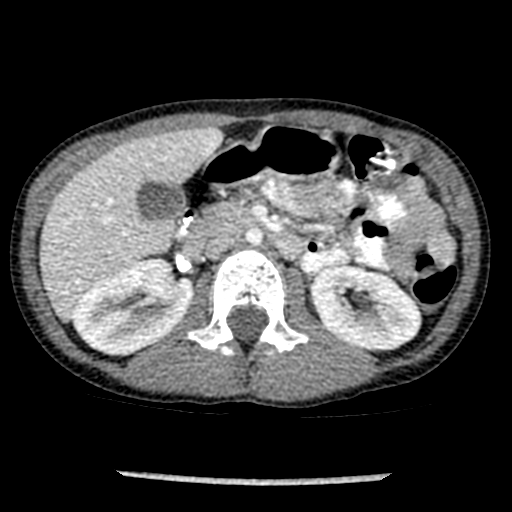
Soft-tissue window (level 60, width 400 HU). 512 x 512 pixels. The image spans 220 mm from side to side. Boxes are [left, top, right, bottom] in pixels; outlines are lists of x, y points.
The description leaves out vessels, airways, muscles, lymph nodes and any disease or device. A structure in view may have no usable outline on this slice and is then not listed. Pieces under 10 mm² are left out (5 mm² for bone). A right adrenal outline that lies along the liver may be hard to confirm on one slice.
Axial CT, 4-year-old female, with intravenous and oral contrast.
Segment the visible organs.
The spinal canal is at [230, 306, 264, 336]. Liver: outline 204,127 220,129 223,139 188,178 181,183 149,179 135,188 134,203 143,218 175,222 167,250 144,255 85,288 74,300 69,319 63,322 50,302 40,269 42,227 55,196 79,171 122,142. Gallbladder at [136, 182, 184, 218]. Stomach: outline 266,123 311,125 327,132 338,148 334,169 318,181 268,178 229,195 203,194 197,182 199,170 218,151 253,139. Duodenum at outline 211,202 225,202 239,206 248,211 256,222 251,225 222,231 213,235 207,242 199,263 194,264 186,256 184,247 193,222 203,207. The small intestine is at outline 332,177 376,191 397,191 418,185 436,199 445,215 447,233 412,239 401,253 400,273 396,276 359,262 335,263 308,273 281,255 270,242 267,227 275,211 261,195 258,186 267,180 300,184. The large intestine is at outline 189,206 196,208 197,211 184,238 182,250 185,258 193,266 193,270 190,273 183,274 176,267 174,244 178,221 187,207; outline 350,133 368,134 392,145 419,168 424,178 405,187 389,189 371,188 355,183 350,177 345,156 346,137; outline 425,240 446,242 454,250 458,262 458,278 453,292 442,311 434,316 430,316 412,297 402,277 403,257 406,250 414,243. Right kidney: outline 153,258 166,261 177,280 184,278 191,283 191,300 181,319 155,341 125,355 107,354 89,345 77,332 72,318 80,297 98,282. The left kidney is at outline 340,267 365,270 396,284 417,310 419,326 416,332 395,347 367,349 345,340 330,329 316,311 311,289 320,273. Bones at outline 245,250 255,250 262,254 278,271 285,292 282,308 284,321 292,330 305,335 307,341 296,343 290,350 279,351 274,344 261,340 269,316 263,307 252,303 235,304 230,308 225,319 232,337 219,343 214,349 203,347 195,339 188,337 189,332 202,330 211,323 213,285 220,266 228,257. Skin surface at outline 280,97 340,101 406,120 435,135 464,163 485,207 490,234 490,265 478,313 456,348 439,365 417,379 308,409 142,401 99,389 64,369 45,351 26,324 10,276 9,245 14,211 22,187 36,165 74,133 139,108 200,98.